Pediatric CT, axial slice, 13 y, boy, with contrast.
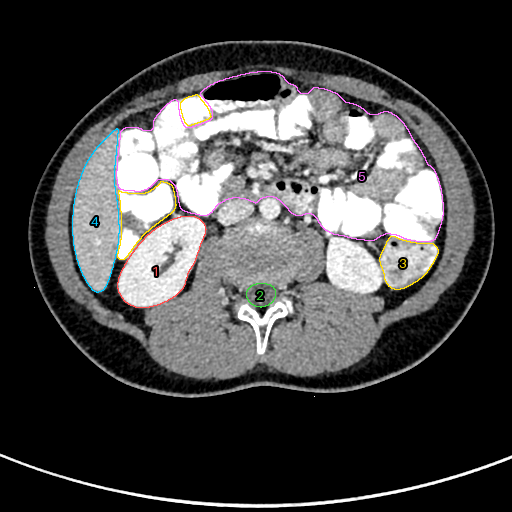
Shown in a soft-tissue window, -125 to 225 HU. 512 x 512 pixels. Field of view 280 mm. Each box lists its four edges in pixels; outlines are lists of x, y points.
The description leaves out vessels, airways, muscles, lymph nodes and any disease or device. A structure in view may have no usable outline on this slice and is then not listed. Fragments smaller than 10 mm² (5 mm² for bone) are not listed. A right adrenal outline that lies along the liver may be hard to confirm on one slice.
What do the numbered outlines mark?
1: right kidney
2: vertebral canal
3: large bowel
4: liver
5: small bowel
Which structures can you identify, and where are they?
Vertebral canal: left=246, top=283, right=275, bottom=307. Liver: outline (116, 128) (114, 185) (118, 208) (118, 244) (107, 284) (103, 290) (96, 292) (86, 282) (76, 259) (72, 235) (73, 204) (87, 160). Small bowel: outline (257, 71) (279, 73) (301, 93) (307, 93) (313, 87) (324, 88) (370, 114) (388, 111) (396, 115) (439, 181) (443, 215) (435, 239) (415, 241) (386, 233) (374, 240) (364, 240) (333, 234) (325, 230) (312, 214) (295, 215) (272, 196) (263, 197) (255, 203) (244, 198) (229, 198) (209, 214) (199, 215) (180, 208) (176, 188) (167, 179) (158, 179) (141, 191) (118, 187) (117, 156) (123, 128) (150, 130) (156, 115) (173, 99) (178, 101) (179, 114) (186, 127) (205, 122) (212, 117) (212, 111) (200, 95) (204, 88) (225, 78). Large bowel at outline (160, 181) (167, 182) (173, 187) (176, 204) (174, 210) (147, 231) (124, 259) (119, 259) (117, 253) (121, 238) (121, 212) (118, 190) (128, 193) (144, 193) (152, 189); left=180, top=94, right=211, bottom=125; left=379, top=236, right=438, bottom=289. Right kidney at outline (180, 216) (195, 216) (204, 223) (206, 229) (183, 288) (172, 298) (157, 305) (135, 307) (128, 304) (117, 288) (124, 264) (147, 234). The left kidney is at left=326, top=237, right=381, bottom=294. Bone: outline (285, 301) (290, 302) (291, 310) (289, 309) (283, 317) (279, 317) (274, 320) (267, 335) (264, 351) (263, 353) (258, 353) (256, 333) (253, 326) (248, 321) (242, 320) (238, 317) (240, 307) (244, 304) (247, 304) (257, 313) (260, 318) (262, 318) (266, 312) (277, 302) (280, 302) (285, 305). Body surface (skin): outline (228, 40) (309, 42) (372, 62) (426, 96) (451, 121) (475, 155) (493, 206) (495, 230) (489, 267) (461, 322) (428, 357) (410, 369) (366, 387) (335, 393) (256, 386) (207, 397) (174, 397) (127, 385) (103, 371) (70, 340) (50, 312) (32, 270) (28, 220) (34, 193) (52, 155) (76, 123) (131, 76) (177, 52).